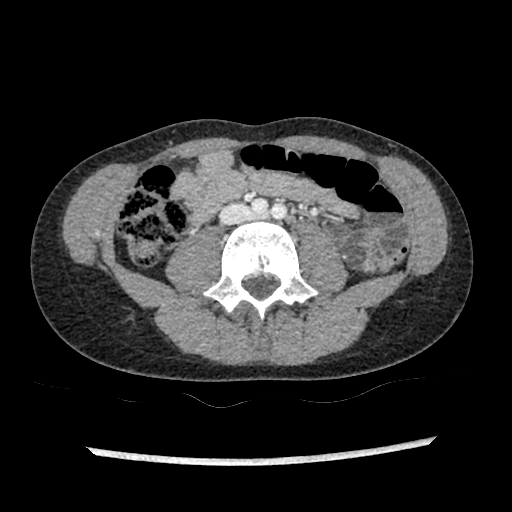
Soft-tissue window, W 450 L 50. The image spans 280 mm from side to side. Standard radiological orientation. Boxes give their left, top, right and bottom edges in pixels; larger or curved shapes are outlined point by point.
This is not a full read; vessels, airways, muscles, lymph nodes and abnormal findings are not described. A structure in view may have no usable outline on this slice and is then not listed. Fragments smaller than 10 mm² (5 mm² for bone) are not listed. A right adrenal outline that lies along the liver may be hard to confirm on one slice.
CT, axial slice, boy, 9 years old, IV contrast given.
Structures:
| Structure | Location |
|---|---|
| Small intestine | outline (256, 142) (277, 144) (297, 151) (356, 157) (376, 166) (382, 183) (398, 197) (407, 216) (408, 229) (400, 244) (368, 272) (354, 271) (345, 263) (340, 250) (323, 228) (326, 224) (347, 224) (344, 218) (304, 201) (282, 197) (267, 199) (256, 191) (224, 205) (211, 222) (190, 231) (190, 213) (172, 195) (180, 170) (201, 154) |
| Large intestine | outline (156, 163) (165, 163) (174, 170) (176, 175) (170, 195) (187, 210) (188, 226) (170, 254) (159, 264) (146, 270) (136, 267) (130, 261) (126, 245) (115, 234) (115, 222) (120, 205) (133, 181) (143, 170); outline (408, 234) (409, 249) (408, 254) (403, 262) (394, 269) (384, 273) (374, 273) (374, 267) (394, 252) (402, 244) |
| Bones | outline (252, 222) (267, 222) (285, 230) (294, 243) (299, 275) (317, 292) (302, 302) (295, 300) (288, 304) (277, 299) (265, 308) (262, 318) (257, 308) (244, 299) (228, 311) (217, 299) (204, 294) (222, 276) (221, 260) (227, 239) (235, 229) with a hole (259, 270) (275, 274) (281, 280) (280, 286) (262, 301) (252, 297) (240, 283) (245, 275) |
| Skin surface | outline (298, 117) (328, 118) (394, 140) (426, 159) (452, 189) (469, 229) (472, 276) (459, 315) (434, 343) (400, 363) (349, 377) (304, 381) (179, 381) (102, 365) (76, 351) (55, 332) (44, 317) (34, 293) (31, 244) (44, 203) (72, 168) (110, 146) (179, 122) (215, 119) (261, 124) |